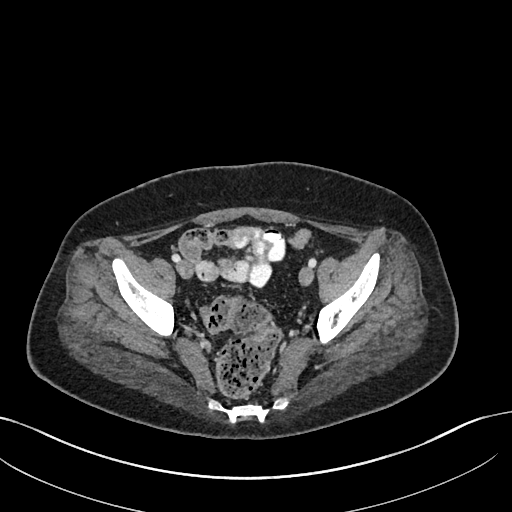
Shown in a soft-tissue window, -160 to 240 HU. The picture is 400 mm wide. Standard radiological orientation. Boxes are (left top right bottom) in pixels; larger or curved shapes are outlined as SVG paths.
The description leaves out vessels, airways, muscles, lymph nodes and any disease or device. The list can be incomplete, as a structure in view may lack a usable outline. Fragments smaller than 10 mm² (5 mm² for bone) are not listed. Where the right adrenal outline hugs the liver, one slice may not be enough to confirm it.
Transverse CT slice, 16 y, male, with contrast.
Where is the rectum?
Outline M267 325L278 326L283 333L271 359L269 370L249 395L241 398L224 395L218 387L215 374L216 359L220 349L231 339L253 334Z.
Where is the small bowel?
Outline M243 225L274 228L284 236L285 255L281 260L269 263L272 270L266 283L257 287L247 281H229L220 275L212 281L199 279L195 273V265L183 256L178 247L181 235L190 228L202 227L215 231Z with a hole M214 245L241 249L244 255L220 257L215 263L203 260L201 253Z.
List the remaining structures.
- Large bowel: (199 294 273 334); (288 228 311 249)
- Bone: outline M115 259H120L126 265L133 278L143 288L171 305L173 309V328L170 334L162 335L153 330L138 316L123 298L112 268V263Z; outline M210 400H214L219 403L226 410H231L234 407L251 405L260 406L263 410H267V412L262 421H260L258 417L254 414H240L236 416V419L233 422L225 411L220 409H211L209 407Z; (274 398 287 408); outline M375 253L379 256V265L376 281L371 293L337 334L326 342H322L317 328L320 311L345 293L355 283L369 259Z
- Body surface (skin): outline M258 162H299L337 170L382 186L417 209L437 243L459 322L453 356L434 381L380 411L314 431L278 439H209L155 429L97 409L57 389L32 370L26 356V337L36 299L66 233L85 212L121 192L173 172Z